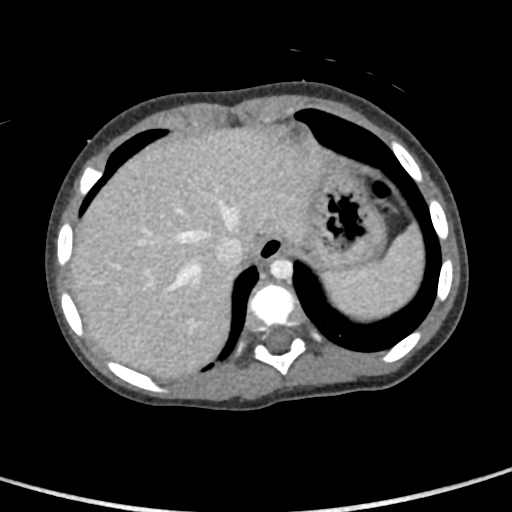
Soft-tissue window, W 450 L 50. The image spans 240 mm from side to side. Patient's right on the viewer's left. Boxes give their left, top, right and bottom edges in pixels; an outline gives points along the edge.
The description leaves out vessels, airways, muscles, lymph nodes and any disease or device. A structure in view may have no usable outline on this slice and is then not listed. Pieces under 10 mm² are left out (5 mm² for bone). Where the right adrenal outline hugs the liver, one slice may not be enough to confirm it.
Transverse CT slice, 2-year-old male, contrast given.
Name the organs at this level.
Spinal canal, right lung, left lung, esophagus, liver, spleen, stomach and large intestine.
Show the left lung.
Outline (303, 110) (329, 114) (372, 134) (395, 157) (427, 207) (439, 246) (435, 295) (419, 323) (388, 347) (362, 351) (341, 345) (326, 336) (305, 311) (298, 296) (294, 285) (295, 266) (300, 264) (309, 272) (324, 302) (350, 326) (372, 326) (402, 311) (422, 288) (428, 266) (422, 225) (400, 186) (382, 168) (323, 143) (311, 127) (298, 118) (298, 113).
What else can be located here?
- Spinal canal: outline (275, 328) (282, 328) (287, 331) (291, 336) (288, 348) (280, 353) (271, 350) (266, 343) (268, 333)
- Right lung: outline (148, 130) (161, 130) (164, 131) (164, 133) (145, 145) (122, 163) (99, 188) (84, 208) (83, 206) (85, 200) (90, 191) (104, 174) (106, 164) (112, 153) (130, 138); outline (248, 268) (255, 269) (257, 273) (257, 279) (247, 296) (247, 301) (245, 305) (245, 316) (241, 330) (231, 350) (227, 354) (222, 355) (231, 330) (234, 286) (238, 277)
- Esophagus: outline (270, 236) (277, 236) (281, 238) (284, 241) (284, 247) (272, 259) (264, 262) (258, 257) (258, 250) (262, 243)
- Liver: outline (254, 126) (282, 127) (300, 132) (319, 151) (343, 167) (341, 171) (325, 175) (321, 181) (309, 211) (303, 248) (296, 249) (283, 236) (270, 233) (244, 261) (242, 242) (236, 236) (226, 235) (215, 242) (216, 260) (225, 267) (239, 266) (239, 270) (229, 289) (229, 323) (224, 343) (218, 354) (201, 369) (187, 375) (162, 377) (115, 358) (96, 342) (86, 328) (74, 290) (73, 252) (84, 215) (113, 175) (154, 142) (188, 132)
- Spleen: outline (413, 222) (421, 234) (424, 256) (421, 279) (415, 292) (394, 311) (372, 320) (355, 319) (339, 309) (319, 274) (360, 266) (380, 258) (392, 241)
- Stomach: outline (342, 172) (352, 172) (363, 182) (371, 203) (384, 222) (387, 244) (384, 252) (375, 259) (332, 269) (322, 267) (312, 258) (306, 246) (307, 234) (311, 209) (324, 178)
- Large intestine: outline (369, 177) (381, 177) (387, 180) (401, 197) (403, 202) (403, 212) (401, 216) (395, 221) (386, 221) (372, 202) (364, 181) (366, 178)
- Bones: left=58, top=225, right=71, bottom=262; left=62, top=295, right=81, bottom=333; left=80, top=168, right=99, bottom=192; outline (111, 363) (119, 364) (146, 376) (157, 387) (157, 390) (145, 389) (126, 381) (112, 371) (109, 366); outline (269, 285) (279, 286) (283, 288) (291, 295) (293, 299) (292, 309) (287, 315) (286, 321) (283, 323) (268, 324) (257, 316) (252, 310) (251, 302) (254, 296) (261, 289); outline (297, 339) (303, 343) (303, 350) (294, 358) (286, 371) (284, 372) (280, 371) (271, 364) (259, 359) (256, 355) (256, 349) (259, 346) (263, 347) (272, 355) (283, 355) (291, 349) (293, 342); left=385, top=334, right=418, bottom=361; left=393, top=144, right=420, bottom=179; left=430, top=202, right=447, bottom=237; left=438, top=262, right=451, bottom=298
- Skin surface: outline (294, 80) (334, 86) (371, 102) (404, 126) (438, 166) (455, 201) (467, 252) (467, 294) (455, 328) (418, 369) (398, 383) (382, 389) (295, 399) (243, 411) (150, 405) (113, 391) (101, 383) (70, 348) (54, 314) (46, 283) (44, 252) (48, 224) (58, 191) (70, 167) (103, 126) (146, 100) (178, 92) (230, 91)